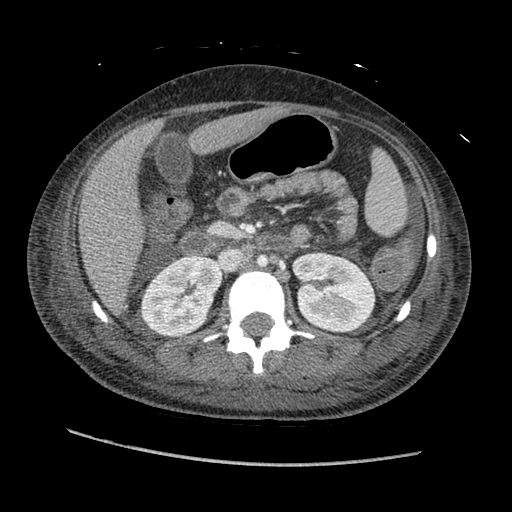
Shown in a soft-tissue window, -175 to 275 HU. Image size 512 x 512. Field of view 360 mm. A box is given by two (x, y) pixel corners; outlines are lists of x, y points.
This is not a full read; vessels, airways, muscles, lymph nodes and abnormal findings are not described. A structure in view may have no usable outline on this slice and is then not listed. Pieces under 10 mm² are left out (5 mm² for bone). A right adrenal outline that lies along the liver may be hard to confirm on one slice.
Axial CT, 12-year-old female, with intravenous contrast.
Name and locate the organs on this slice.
Spinal canal: (242, 313)-(273, 336)
Liver: outline (159, 116) (165, 116) (165, 119) (144, 151) (136, 180) (145, 226) (144, 239) (129, 286) (125, 312) (117, 316) (93, 287) (84, 269) (77, 233) (79, 203) (88, 178) (113, 143) (126, 132); outline (278, 105) (284, 105) (289, 109) (255, 134) (239, 143) (206, 155) (199, 154) (189, 143) (190, 134) (202, 125)
Gallbladder: (156, 132)-(192, 184)
Spleen: outline (374, 146) (380, 148) (389, 156) (399, 173) (405, 191) (406, 220) (392, 236) (381, 236) (373, 231) (368, 225) (364, 214) (366, 191) (372, 174) (371, 153)
Stomach: outline (295, 114) (313, 116) (328, 127) (334, 140) (333, 151) (328, 159) (317, 166) (287, 175) (271, 175) (256, 180) (235, 177) (229, 168) (232, 152) (253, 140) (275, 121)
Pancreas: (208, 221)-(244, 238)
Duodenum: outline (195, 230) (203, 230) (207, 232) (213, 242) (250, 241) (255, 240) (263, 233) (285, 234) (290, 241) (290, 248) (286, 251) (263, 251) (257, 246) (213, 248) (206, 255) (184, 255) (180, 250) (180, 242) (184, 235)
Small intestine: outline (324, 169) (342, 175) (358, 202) (357, 227) (353, 236) (347, 241) (343, 241) (338, 236) (335, 225) (335, 205) (328, 195) (300, 195) (264, 201) (252, 205) (236, 217) (229, 216) (218, 208) (218, 198) (227, 188) (238, 187) (253, 192) (297, 174); (291, 223)-(311, 243)
Large intestine: (145, 187)-(193, 245); (370, 233)-(416, 292)
Right kidney: outline (192, 255) (205, 256) (215, 261) (221, 279) (213, 292) (205, 319) (197, 329) (183, 335) (164, 335) (145, 322) (142, 315) (144, 295) (161, 271) (177, 260)
Left kidney: outline (314, 252) (335, 254) (348, 259) (363, 271) (371, 283) (375, 295) (373, 308) (363, 322) (349, 331) (321, 329) (309, 322) (299, 310) (297, 298) (301, 282) (292, 269) (292, 263) (298, 256)
Skeleton: (93, 302)-(107, 321); (204, 334)-(217, 341); outline (251, 271) (268, 273) (276, 279) (283, 293) (283, 320) (286, 326) (293, 332) (305, 332) (313, 336) (310, 338) (294, 333) (289, 338) (288, 347) (282, 350) (266, 351) (262, 357) (263, 370) (260, 373) (254, 372) (253, 360) (247, 352) (236, 354) (227, 349) (230, 340) (227, 334) (229, 330) (225, 327) (230, 325) (232, 318) (228, 301) (230, 290) (242, 274) with a hole (259, 311) (266, 311) (272, 315) (273, 329) (261, 339) (254, 339) (242, 332) (239, 321) (242, 317); (397, 302)-(409, 320); (427, 235)-(436, 256)
Outer skin contour: outline (228, 64) (290, 68) (332, 80) (358, 92) (400, 120) (427, 145) (457, 194) (471, 252) (471, 279) (463, 313) (448, 343) (421, 377) (376, 407) (337, 419) (308, 421) (218, 419) (151, 407) (122, 397) (91, 378) (55, 343) (36, 311) (26, 268) (28, 236) (38, 202) (62, 161) (96, 126) (142, 94) (184, 74)